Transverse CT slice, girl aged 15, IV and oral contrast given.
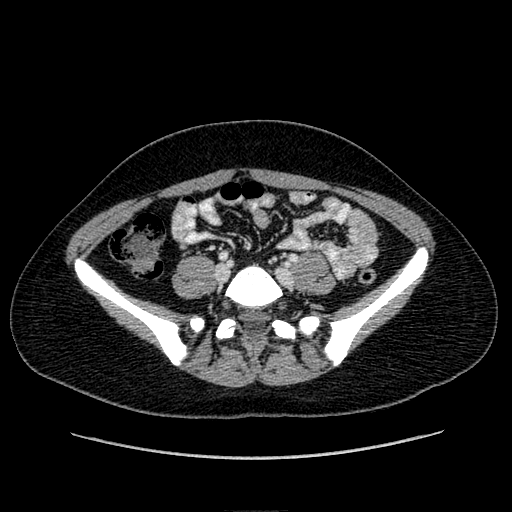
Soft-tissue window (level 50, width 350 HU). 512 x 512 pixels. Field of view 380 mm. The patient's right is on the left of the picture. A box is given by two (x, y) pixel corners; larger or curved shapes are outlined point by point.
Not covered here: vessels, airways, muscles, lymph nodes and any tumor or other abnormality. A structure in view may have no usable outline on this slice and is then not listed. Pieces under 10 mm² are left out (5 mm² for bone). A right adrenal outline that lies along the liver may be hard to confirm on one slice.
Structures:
Small bowel: outline (249, 179) (260, 182) (276, 196) (272, 207) (261, 208) (269, 217) (270, 221) (267, 226) (261, 228) (256, 225) (253, 215) (243, 207) (234, 207) (216, 201) (214, 206) (221, 224) (209, 223) (199, 215) (195, 221) (195, 228) (229, 238) (235, 251) (230, 244) (217, 239) (180, 249) (172, 235) (170, 225) (177, 200) (185, 194) (199, 200) (210, 196) (220, 185) (229, 180) (244, 182); outline (289, 189) (310, 190) (317, 195) (329, 194) (367, 213) (377, 229) (379, 254) (376, 259) (369, 265) (361, 266) (352, 277) (339, 280) (322, 252) (276, 248) (276, 244) (291, 233) (294, 219) (325, 211) (316, 201) (304, 205) (294, 204) (288, 194)
Large bowel: outline (140, 212) (151, 212) (165, 221) (165, 242) (162, 251) (165, 267) (161, 277) (153, 282) (143, 281) (129, 273) (112, 260) (107, 249) (107, 241) (110, 235) (120, 228) (128, 229) (134, 216); outline (363, 268) (372, 268) (375, 270) (375, 278) (372, 282) (362, 283) (358, 281) (359, 272)
Bone: outline (77, 260) (88, 265) (110, 287) (134, 305) (152, 315) (168, 320) (177, 326) (177, 334) (185, 346) (185, 355) (179, 360) (178, 364) (171, 361) (155, 334) (146, 324) (127, 310) (90, 288) (79, 278) (75, 269); (190, 318)-(203, 331); outline (225, 319) (231, 319) (235, 322) (231, 326) (233, 328) (233, 333) (229, 337) (219, 338) (216, 335) (216, 332) (218, 326); outline (249, 267) (258, 267) (266, 272) (280, 288) (282, 293) (281, 295) (269, 303) (259, 306) (243, 305) (226, 295) (226, 290) (236, 275) (240, 271); outline (275, 320) (281, 320) (289, 324) (294, 329) (294, 337) (291, 338) (279, 336) (272, 325) (272, 323); outline (310, 316) (316, 317) (319, 321) (317, 326) (311, 333) (306, 333) (301, 329) (300, 321) (303, 318); outline (420, 248) (423, 248) (427, 253) (427, 261) (423, 271) (366, 320) (354, 336) (345, 356) (339, 363) (334, 364) (334, 361) (328, 356) (325, 350) (332, 332) (330, 323) (348, 318) (374, 302) (397, 279)
Body surface (skin): outline (236, 120) (283, 120) (337, 134) (376, 157) (442, 213) (477, 253) (493, 284) (497, 322) (485, 354) (450, 382) (404, 403) (367, 413) (319, 419) (246, 417) (218, 421) (151, 417) (100, 403) (35, 373) (16, 344) (10, 308) (18, 279) (43, 240) (108, 173) (140, 148) (179, 130)